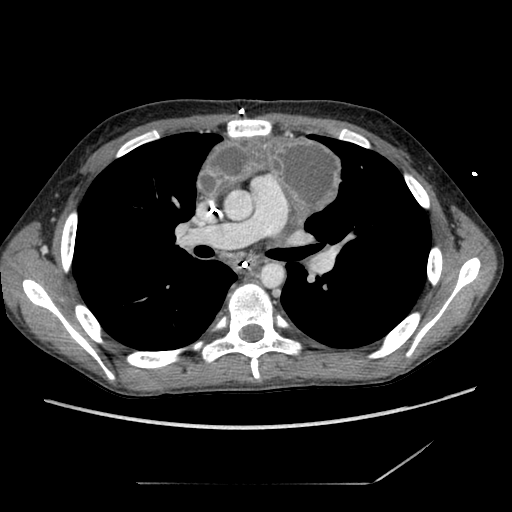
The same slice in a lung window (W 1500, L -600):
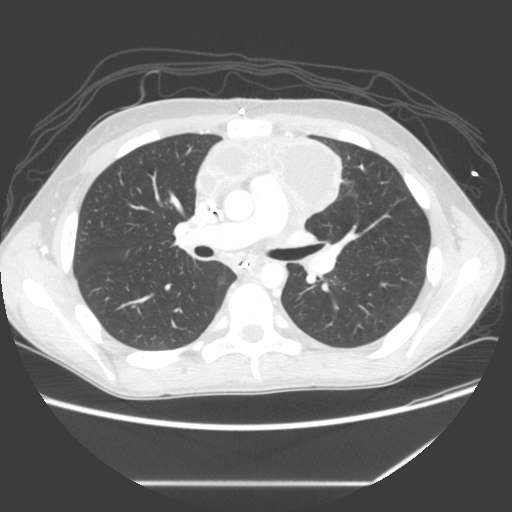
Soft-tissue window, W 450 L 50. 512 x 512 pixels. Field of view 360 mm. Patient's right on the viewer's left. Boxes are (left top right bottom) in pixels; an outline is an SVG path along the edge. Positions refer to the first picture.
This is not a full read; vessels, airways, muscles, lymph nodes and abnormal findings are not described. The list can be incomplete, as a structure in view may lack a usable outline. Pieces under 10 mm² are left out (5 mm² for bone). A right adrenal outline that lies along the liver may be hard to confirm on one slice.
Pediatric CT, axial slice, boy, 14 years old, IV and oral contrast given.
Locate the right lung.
Outline M187 132L215 134L220 139L211 146L199 166L195 176V208L189 218L173 228V244L198 260H216L224 264L236 279L225 292L211 322L196 339L174 349H137L114 338L102 326L80 292L72 270L78 214L90 185L115 160L145 144Z with a hole M171 193L180 202V211L169 200Z with a hole M145 295L149 297L142 302L128 303Z; (195 246 212 257).
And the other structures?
- Spinal canal: (240 324 262 341)
- Left lung: outline M322 137L354 144L390 162L425 213L431 233L425 280L415 302L384 335L356 347H333L311 337L290 318L280 300L288 277V262L284 260L283 249L321 243L307 230L306 221L337 198L343 181L342 160L320 140Z with a hole M354 226L358 236L340 251L334 268L321 280L309 284L303 267L294 260L317 250L324 241H338Z with a hole M324 281L328 283L326 292L321 288Z
- Thymus: outline M280 137L307 138L337 157L340 163L338 184L329 204L312 213H299L280 180L265 167L248 173L215 195L205 196L198 192L199 172L218 144L236 138Z
- Esophagus: (229 252 259 277)
- Skeleton: outline M27 279L34 281L43 288L66 321L89 344L103 365L113 375L112 379L108 377L98 361L70 335L60 319L54 313L47 308L35 304L26 295L22 284L24 280Z; (61 214 76 270); outline M78 305L85 307L97 321L100 329V342L92 339L88 335L76 317L75 309Z; outline M154 130L157 132L159 136L158 137L145 141L122 155H117L121 147L127 142L144 134L151 133Z; (128 350 179 368); (181 342 201 351); outline M246 284H254L266 294L271 304L272 327L277 334L299 344V351L296 355L275 350L259 355L256 358L259 374L257 378L252 373V359L243 353L228 352L211 361L206 360L202 353L207 345L227 335L231 320L230 300L234 292Z with a hole M249 323H257L263 328L264 336L259 341L250 343L239 337V330Z; (217 317 225 327); (228 120 270 137); (277 316 286 326); outline M344 129L364 138L368 142L369 146L365 147L353 141L340 138L339 135L341 131Z; outline M415 313L419 315V320L416 328L399 347L386 355L380 357H370L372 354L382 348L386 337L394 328L407 317Z; outline M405 176L412 177L424 189L429 199V205L427 207H424L418 202L410 190L406 182Z; outline M472 258H477L480 263L476 277L469 283L464 285L456 293L439 318L420 339L411 354L408 356L406 355L420 330L437 315L452 294L457 283L461 267L469 259Z; (427 248 442 284)
- Outer skin contour: outline M181 99L332 100L376 110L401 126L451 178L493 233L501 249V275L473 322L452 344L410 373L381 385L344 389L304 387L264 393L160 395L135 399L106 391L35 345L13 324L1 296V240L64 159L95 127L136 106Z